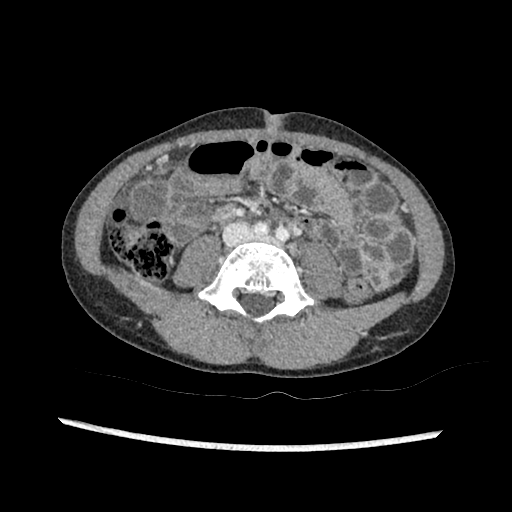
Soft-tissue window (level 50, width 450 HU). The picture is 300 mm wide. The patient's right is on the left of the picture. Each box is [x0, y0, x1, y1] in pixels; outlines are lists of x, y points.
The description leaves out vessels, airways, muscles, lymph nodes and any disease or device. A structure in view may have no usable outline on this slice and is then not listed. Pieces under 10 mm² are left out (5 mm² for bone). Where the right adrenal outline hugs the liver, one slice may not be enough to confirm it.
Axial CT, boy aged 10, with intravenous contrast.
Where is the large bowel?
Outline 116,206 126,210 128,221 133,225 138,226 150,220 159,221 172,239 175,249 169,259 167,275 162,281 150,281 139,277 114,254 109,243 108,233 111,223 110,211; [153, 159, 178, 174]; [343, 273, 372, 303]; area 14.3 cm².
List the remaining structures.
Small bowel: outline 260,138 327,150 339,160 350,158 360,161 370,166 377,177 395,191 398,211 413,238 411,258 397,282 376,290 363,272 347,273 321,240 294,223 271,217 269,211 276,207 287,216 337,224 330,213 302,207 272,193 262,181 248,176 235,192 201,196 210,206 233,202 235,211 228,217 211,222 184,244 170,235 160,219 137,221 128,211 125,200 136,185 151,177 167,178 196,146 219,140 253,141; area 71.4 cm²
Bone: outline 254,241 269,243 284,251 296,269 302,289 313,300 312,304 304,306 293,316 276,314 260,322 255,319 264,316 284,300 284,294 280,290 261,291 235,287 232,296 242,307 244,315 232,309 219,310 206,299 199,297 198,294 217,277 228,255 238,245
Body surface (skin): outline 235,107 254,107 277,113 302,112 343,124 392,156 425,188 449,230 454,267 442,310 415,342 381,361 331,375 272,377 255,373 214,373 180,365 130,345 107,331 81,306 68,285 61,256 64,221 81,190 104,166 136,144 202,114